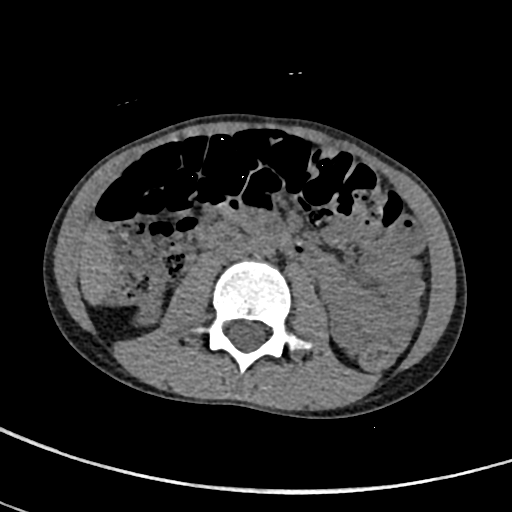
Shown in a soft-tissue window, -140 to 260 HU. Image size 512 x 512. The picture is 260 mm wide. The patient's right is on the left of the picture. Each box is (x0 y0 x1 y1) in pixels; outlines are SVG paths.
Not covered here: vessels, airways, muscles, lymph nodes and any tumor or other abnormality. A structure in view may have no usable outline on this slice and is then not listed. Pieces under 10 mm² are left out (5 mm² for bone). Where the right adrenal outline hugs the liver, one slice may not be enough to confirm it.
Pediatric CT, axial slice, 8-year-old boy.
On this slice:
Liver: outline M89 220L93 222L103 238L111 254L115 268L111 288L103 302L96 307L84 299L80 290L78 275L80 247L84 230Z
Small bowel: outline M254 126L283 128L351 151L374 165L397 188L389 185L356 188L352 196L355 203L353 216L367 235L381 237L402 219L409 208L427 239L424 249L416 255L422 262L425 281L420 299L422 313L403 352L390 339L379 337L365 343L355 358L345 356L334 342L328 311L314 279L302 264L284 253H259L234 260L216 250L199 253L187 245H174L141 259L116 264L91 215L103 188L132 159L156 144L193 134Z with a hole M317 205L333 207L339 216L331 227L315 232L305 225L303 214Z
Large bowel: outline M177 247H186L190 251L191 262L176 284L166 290L158 302L122 307L103 306L114 285L118 266L133 264Z; outline M318 207L331 208L337 213V216L331 225L316 230L311 228L306 223L305 215L308 211Z; outline M387 187L393 188L401 195L404 201V211L401 218L385 233L381 235H371L360 226L356 219L355 211L357 204L354 198V192L357 190H376Z; outline M377 340H387L391 342L397 348L399 355L395 362L389 368L383 371L369 373L364 371L359 366L357 358L361 350L366 345Z
Right kidney: outline M152 305L157 306L160 309L161 314L159 318L154 323L149 325H136L134 322L135 314L141 308Z
Bone: outline M242 262L266 264L280 274L289 292V309L283 320L284 331L288 336L310 345L293 349L285 341L279 356L265 353L243 371L227 350L210 347L209 331L217 317L214 306L216 285L229 268Z with a hole M240 317L259 319L274 331L269 340L247 354L237 350L221 331L223 321Z
Body surface (skin): outline M220 114L298 119L331 126L398 161L434 194L459 244L465 271L466 304L461 331L451 354L438 373L420 389L368 413L326 419L292 417L233 405L177 401L140 391L114 379L86 360L63 336L46 298L43 261L48 234L68 194L96 163L115 150L175 124Z